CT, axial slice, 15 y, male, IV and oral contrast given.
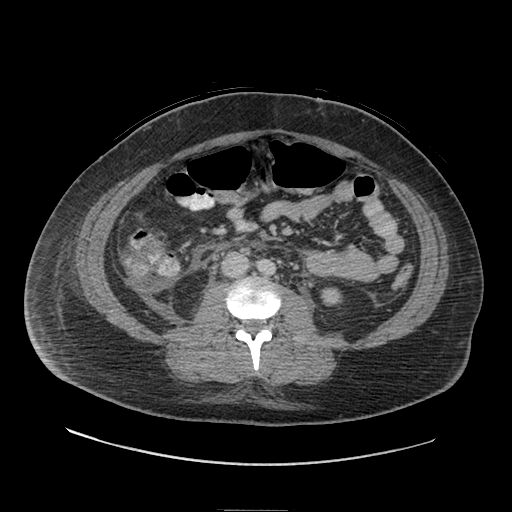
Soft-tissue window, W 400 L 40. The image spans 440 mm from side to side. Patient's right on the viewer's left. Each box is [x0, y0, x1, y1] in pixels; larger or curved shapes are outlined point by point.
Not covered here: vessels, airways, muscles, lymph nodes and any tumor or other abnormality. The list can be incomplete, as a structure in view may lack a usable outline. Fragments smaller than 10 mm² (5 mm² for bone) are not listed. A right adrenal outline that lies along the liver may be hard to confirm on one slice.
Anatomy:
| Organ or tissue | Where |
|---|---|
| Large intestine | outline 142,224 148,226 173,250 180,267 176,274 170,276 152,270 137,280 132,280 125,274 120,263 120,249 128,236; outline 274,137 288,143 293,139 304,141 342,158 347,164 346,175 306,197 291,196 280,188 273,193 262,192 249,201 226,204 216,201 214,194 192,179 186,170 189,160 236,144 251,147 270,164 266,143; outline 406,262 413,265 413,270 405,285 401,289 393,291 391,286 394,279 402,265 |
| Small intestine | outline 180,169 185,170 187,175 195,184 205,188 213,195 214,206 212,208 206,210 191,210 178,203 168,194 164,186 164,180 170,173; outline 233,206 244,207 246,210 243,216 248,220 257,221 259,223 259,228 249,233 236,233 234,230 234,224 226,216 227,211; outline 359,174 369,174 375,178 379,187 377,197 395,220 397,233 404,242 404,249 396,254 398,266 369,282 315,275 308,270 307,260 323,252 357,247 369,253 377,262 387,254 385,240 369,225 369,219 362,209 363,202 335,201 303,222 279,216 265,223 259,219 259,214 273,200 301,202 330,193 340,182 351,180 |
| Left kidney | outline 330,286 335,286 339,289 341,294 341,301 338,304 328,306 322,301 321,293 324,288 |
| Skeleton | outline 239,286 244,286 252,290 250,292 251,295 247,297 248,300 251,301 253,304 258,299 256,295 258,291 271,292 279,300 279,307 272,315 262,319 243,319 234,315 227,306 227,298 230,293 236,290; outline 240,329 249,334 252,340 254,340 257,334 264,329 267,329 271,333 271,338 263,341 260,346 260,355 257,369 254,368 249,346 243,340 239,340 236,337 236,333 |
| Outer skin contour | outline 239,90 321,96 363,108 397,128 441,173 469,220 483,270 483,296 471,334 469,357 463,372 448,389 396,411 339,423 272,427 243,422 182,421 149,415 97,397 60,379 41,361 30,342 24,321 26,273 38,238 66,190 95,160 145,121 185,102 |